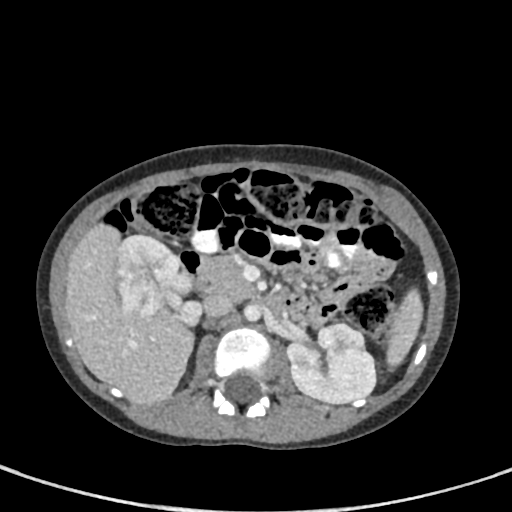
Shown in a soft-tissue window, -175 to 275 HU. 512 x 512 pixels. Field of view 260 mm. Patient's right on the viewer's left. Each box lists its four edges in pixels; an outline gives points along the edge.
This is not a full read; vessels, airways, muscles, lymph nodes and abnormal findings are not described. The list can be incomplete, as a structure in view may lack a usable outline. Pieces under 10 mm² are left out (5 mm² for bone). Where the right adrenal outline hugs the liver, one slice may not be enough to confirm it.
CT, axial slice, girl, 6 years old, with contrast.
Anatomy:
Liver: outline (98, 224) (109, 226) (120, 235) (116, 251) (116, 280) (121, 309) (125, 312) (133, 310) (144, 319) (164, 309) (193, 336) (185, 370) (175, 392) (165, 399) (146, 403) (130, 400) (88, 369) (72, 337) (64, 303) (69, 265) (84, 234)
Large bowel: outline (237, 166) (271, 168) (304, 182) (330, 180) (343, 184) (373, 201) (379, 211) (379, 219) (363, 227) (325, 226) (304, 220) (284, 222) (255, 205) (246, 188) (235, 181) (227, 181) (215, 193) (201, 194) (193, 231) (185, 240) (160, 238) (133, 228) (122, 233) (99, 220) (117, 201) (150, 184) (174, 178) (197, 178); left=341, top=283, right=396, bottom=350
Right kidney: outline (133, 235) (149, 236) (166, 246) (178, 260) (191, 283) (191, 288) (185, 294) (165, 288) (161, 292) (161, 308) (149, 317) (140, 316) (134, 309) (124, 310) (121, 305) (117, 274) (118, 251) (122, 241)
Duodenum: left=178, top=249, right=208, bottom=291
Small bowel: outline (227, 182) (234, 182) (245, 189) (261, 212) (286, 224) (301, 221) (321, 227) (365, 228) (387, 218) (402, 238) (405, 257) (390, 278) (366, 285) (344, 299) (339, 312) (343, 321) (330, 323) (316, 331) (303, 329) (264, 307) (258, 301) (258, 295) (296, 289) (317, 293) (331, 282) (332, 273) (269, 271) (236, 251) (208, 254) (193, 246) (191, 239) (202, 194) (213, 195)
Pancreas: left=206, top=256, right=252, bottom=302
Vertebral canal: left=224, top=373, right=261, bottom=404
Left kidney: outline (337, 323) (345, 324) (361, 333) (364, 347) (373, 358) (375, 371) (375, 384) (371, 392) (365, 397) (344, 403) (331, 403) (303, 393) (293, 379) (286, 352) (289, 343) (302, 344) (315, 352) (325, 367) (325, 352) (318, 343) (318, 333) (321, 329)
Spleen: outline (413, 287) (417, 288) (421, 297) (421, 320) (409, 348) (399, 364) (391, 371) (387, 366) (387, 355) (393, 334) (395, 314) (401, 302)
Bone: left=67, top=340, right=71, bottom=345; left=113, top=390, right=120, bottom=396; left=213, top=390, right=234, bottom=415; left=215, top=328, right=269, bottom=376; left=247, top=396, right=269, bottom=417; left=355, top=400, right=363, bottom=405; left=414, top=344, right=425, bottom=363; left=428, top=273, right=435, bottom=283
Body surface (skin): outline (215, 144) (296, 144) (349, 154) (401, 182) (421, 201) (441, 228) (451, 248) (459, 278) (455, 330) (443, 363) (431, 383) (406, 411) (388, 424) (345, 443) (311, 449) (168, 445) (133, 435) (106, 420) (74, 392) (59, 372) (44, 341) (36, 302) (40, 257) (59, 220) (85, 193) (126, 168) (175, 150)